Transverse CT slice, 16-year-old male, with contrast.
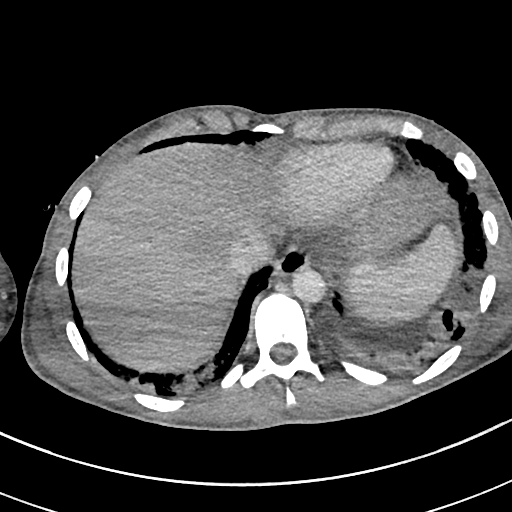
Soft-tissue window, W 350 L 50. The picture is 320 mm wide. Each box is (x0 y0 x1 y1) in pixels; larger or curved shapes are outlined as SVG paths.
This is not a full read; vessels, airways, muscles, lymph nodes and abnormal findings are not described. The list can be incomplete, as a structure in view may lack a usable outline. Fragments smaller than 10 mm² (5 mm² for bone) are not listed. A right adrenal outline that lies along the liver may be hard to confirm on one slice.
Structures:
| Organ or tissue | Where |
|---|---|
| Liver | outline M187 142L232 144L266 157L273 165L275 198L283 224V237L271 258L242 278L219 341L204 362L184 371H145L112 358L88 330L74 293V249L92 198L113 172L137 156Z; outline M394 174L418 176L433 183L453 200L457 215L434 220L416 236L371 262L351 261L343 249L338 224L370 203Z |
| Right lung | outline M90 345L94 346L100 353L116 365L117 368L115 371L110 370L99 361L96 352L92 347H90Z; (162 141 174 145); (198 130 263 143); outline M265 268L269 269V274L266 278L267 284L265 287L257 291L253 297L249 308V319L245 336L231 364L222 374H220L217 371V356L226 339V335L238 306V302L250 278Z |
| Spinal canal | (272 343 294 364) |
| Heart | outline M360 141L383 143L392 150L394 166L384 185L365 205L343 219L306 229L290 228L280 211L276 189V166L280 156L306 145Z |
| Esophagus | (278 247 308 275) |
| Left lung | (335 301 339 307); outline M409 140H420L439 150L453 163L465 179L469 191L475 195L477 207L481 213L482 237L485 246V257L479 266L466 261L458 203L449 193L448 185L440 180L433 170L410 154L406 147Z |
| Spleen | outline M439 222L444 223L453 236L456 256L447 283L429 309L415 319L397 322L370 321L358 316L349 306L344 291L350 268L357 264L385 263L403 258L422 244Z |
| Bones | (55 248 67 285); outline M69 322H72L75 325L81 337L88 358L86 360L74 349L68 338L66 326Z; outline M83 187H86L90 191V197L84 208L75 218H72L70 216L69 211L70 204L74 196Z; outline M136 394L151 395L168 400H181L183 403L177 409L164 412L146 407L141 404L136 399Z; outline M274 294L285 295L301 308L307 333L309 358L317 366L323 379H318L310 371L298 369L287 379L271 373L258 379L249 387H244L239 378L229 387H222L223 379L237 365H241L243 376L258 363L260 349L256 339L255 315L260 303Z with a hole M278 341H289L298 350V354L287 365L280 366L274 363L268 354L269 349Z; (254 124 282 133); (286 389 295 404); outline M343 362L350 363L377 372L383 375L385 377V380L379 384H366L348 373Z; (402 122 421 137); outline M455 346H459L460 350L457 357L449 366L437 375L425 381L419 383H415L413 381L425 372L439 357Z; (454 152 476 178); (480 275 495 311); (483 211 498 244) |
| Skin surface | outline M211 104L235 105L267 114L314 108H387L428 118L458 137L483 163L510 208V353L442 389L376 415L332 423H288L229 433L174 429L137 421L78 401L40 378L29 366L18 335L14 331L2 337L0 334L1 259L15 279L23 284L38 259L55 206L102 152L154 118L182 108Z |